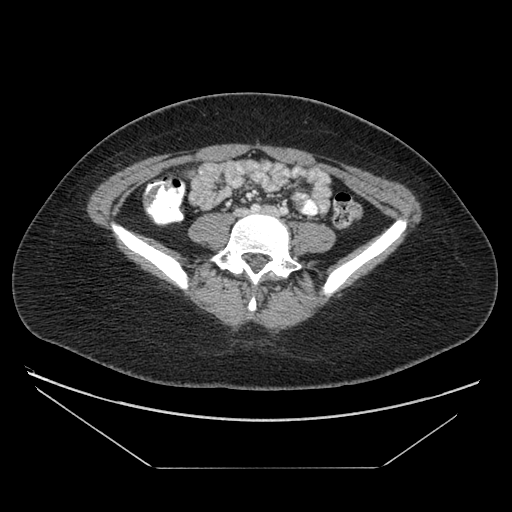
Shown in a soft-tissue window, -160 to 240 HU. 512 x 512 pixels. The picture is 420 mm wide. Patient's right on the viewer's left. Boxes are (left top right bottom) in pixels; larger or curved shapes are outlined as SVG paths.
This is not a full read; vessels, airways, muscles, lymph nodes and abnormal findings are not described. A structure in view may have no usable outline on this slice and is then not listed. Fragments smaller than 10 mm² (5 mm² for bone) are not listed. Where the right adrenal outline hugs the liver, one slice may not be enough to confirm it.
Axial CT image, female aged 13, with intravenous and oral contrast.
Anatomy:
| Organ or tissue | Where |
|---|---|
| Large intestine | (142 172 186 225); (332 192 363 230) |
| Small intestine | outline M251 158L257 161L267 159L271 162H282L289 168L301 165L325 171L331 181L327 213L323 216L305 215L294 207L290 194L295 190L307 192L311 189L302 177L274 192H266L259 185L245 180L233 189L227 199L207 211L195 209L188 203L190 183L186 173L190 168L202 162Z |
| Bones | outline M115 225L129 232L149 246L174 259L185 273L187 286L184 288L180 286L152 262L130 249L114 231L113 226Z; outline M252 214L271 216L286 229L288 253L300 265L299 268H294L285 277L269 270L264 272L254 283L243 268L239 273H235L221 268L212 259L228 244L236 223Z with a hole M246 251L266 253L272 260L255 274L241 258V255Z; (248 298 255 310); outline M397 221L404 222L405 227L395 240L380 253L369 259L353 271L333 291L327 293L324 290V286L333 271L368 248Z |
| Skin surface | outline M227 92L287 94L330 104L384 129L427 160L476 220L495 257L497 292L480 329L461 345L376 381L315 391L263 392L221 387L181 389L146 383L52 345L29 330L14 303L12 267L24 233L61 179L91 148L121 126L170 104Z |